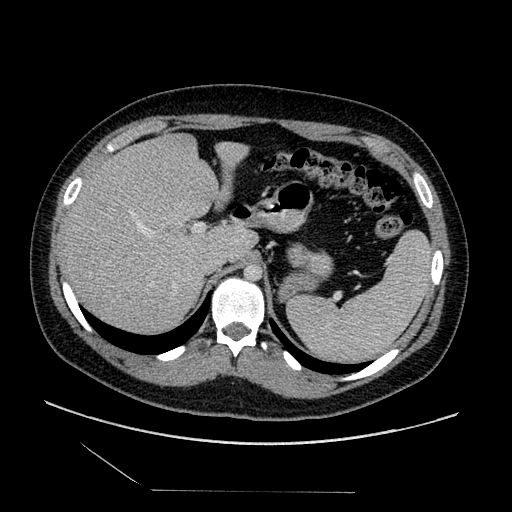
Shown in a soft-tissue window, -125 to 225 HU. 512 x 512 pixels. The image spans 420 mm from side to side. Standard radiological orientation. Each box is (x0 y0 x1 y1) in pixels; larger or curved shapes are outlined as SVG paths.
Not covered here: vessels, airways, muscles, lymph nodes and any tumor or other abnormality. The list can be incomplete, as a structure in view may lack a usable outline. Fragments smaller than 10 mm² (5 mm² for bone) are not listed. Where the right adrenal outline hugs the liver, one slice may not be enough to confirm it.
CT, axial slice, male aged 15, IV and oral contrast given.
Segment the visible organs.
| Structure | Location |
|---|---|
| Liver | outline M171 132L190 133L197 137L198 158L207 165L218 186L221 184V164L215 146L227 140L250 147L235 171L225 206L217 212L210 207L203 216L187 220L183 230L200 236L218 224H234L259 237L245 255L212 270L205 277L197 301L181 320L160 332L140 333L105 321L72 290L62 261L64 230L68 213L84 182L100 161Z |
| Right lung | outline M205 300L208 301L207 312L195 332L176 347L160 353H137L120 347L103 337L86 317V314L89 313L104 324L130 334L157 336L181 326L195 314Z |
| Vertebral canal | (226 322 246 339) |
| Duodenum | (228 203 258 226) |
| Stomach | (253 180 314 235); outline M314 251L328 252L333 258L334 266L329 279L317 290L299 291L293 293L279 304L277 302V292L282 277L287 273L304 269L309 264L311 254Z |
| Large bowel | outline M298 146H308L327 156L345 154L351 156L356 163L377 166L396 177L404 194L390 206V211L397 213L402 208H411L416 213L414 222L394 237L379 238L373 231L378 217L367 210L360 197L331 187L324 189L315 179L300 173L254 171L257 164L272 152L290 151Z |
| Left lung | outline M274 326H276L279 331L298 350L316 360L328 362L330 364H354L359 365L360 367L353 371H347L344 373H325L323 371L311 369L303 365L286 348V346L275 333L273 329Z |
| Spleen | outline M408 229L421 231L431 248L429 288L408 324L388 346L367 359L340 363L314 356L291 327L286 302L300 294H310L331 301L339 309L382 280L399 238Z |
| Pancreas | (288 241 309 268) |
| Bone | outline M65 283L69 286L72 291L79 310L85 322L90 328L89 329H87L78 320L68 305L63 289V285Z; outline M75 177H79L82 183L74 200L66 204L64 203V195L68 186Z; (108 146 112 150); outline M181 346L184 348V350L172 360H162L158 357L161 354Z; outline M229 279H237L253 284L260 291L263 300V317L257 327L255 343L252 346L244 345L236 355H234L227 344L217 341L218 328L212 314L214 293L222 283Z with a hole M232 321H241L252 331L236 342L220 331L222 327Z; (262 343 265 348); outline M284 352H287L300 365L299 369H294L288 364L284 358Z; outline M392 350H397V353L382 368L366 376L357 377L354 379H345L349 376L358 373L378 358Z; outline M416 174H419L424 179L430 191L432 202L431 206L429 207L422 201L416 187L414 181V177Z; (431 251 443 283) |
| Body surface (skin) | outline M203 84H259L362 102L400 119L425 142L457 204L469 257L467 288L457 328L445 354L427 376L388 399L346 415L321 421L263 423L244 418L197 417L144 405L84 375L52 349L38 322L30 288L32 228L50 178L69 150L91 128L120 108L151 94Z |